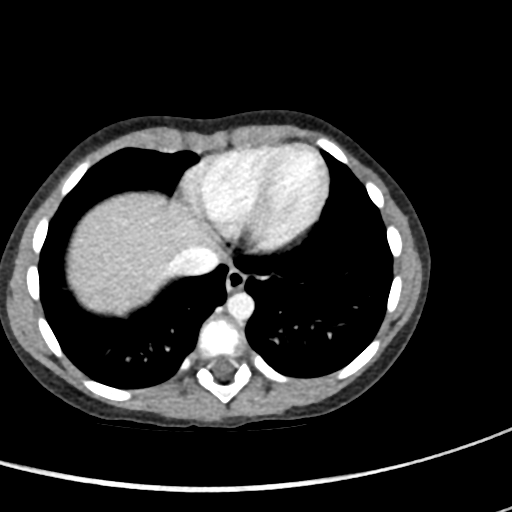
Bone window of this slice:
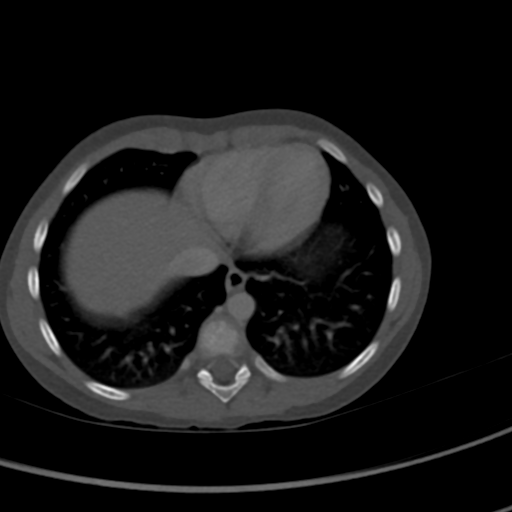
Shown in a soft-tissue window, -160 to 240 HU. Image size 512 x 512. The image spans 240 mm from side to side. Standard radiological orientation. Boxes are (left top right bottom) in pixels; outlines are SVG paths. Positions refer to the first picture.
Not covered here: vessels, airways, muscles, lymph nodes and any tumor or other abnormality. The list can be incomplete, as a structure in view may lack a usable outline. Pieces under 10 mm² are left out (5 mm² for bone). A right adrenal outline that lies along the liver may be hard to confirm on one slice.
Axial CT image, female aged 5, contrast given.
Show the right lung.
Outline M127 148L152 150L160 154L192 152L196 158L181 172L170 190L158 187L120 189L94 201L78 215L59 246L61 282L58 286L70 299L73 308L93 326L125 328L139 322L185 281L207 276L220 266L226 268L223 280L225 300L201 322L193 348L169 376L137 387L103 383L91 377L66 354L46 316L38 270L50 223L64 199L91 168Z with a hole M149 341L155 353L144 365L138 352L145 351Z with a hole M162 343L178 345L167 354L160 345Z with a hole M128 353L134 356V371L126 364H119Z.
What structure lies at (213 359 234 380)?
Spinal canal.
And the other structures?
Liver: outline M177 189L188 206L219 236L227 259L221 262L219 255L209 249L187 247L168 262L163 271V284L137 308L124 314L89 310L75 294L66 272V255L78 224L94 207L112 196L127 192H156L172 198Z
Heart: outline M277 142H304L315 148L328 171L327 192L315 223L294 246L272 253H246L224 239L189 204L181 192L180 183L184 172L197 165L203 156Z
Esophagus: (226 269 244 292)
Left lung: outline M326 153L350 171L379 212L391 254V282L377 330L349 362L321 375H288L275 369L246 336V327L256 310V300L246 290V283L250 278L260 282L276 278L301 286L306 283L283 275L270 264L286 259L305 266L315 258L311 246L307 252L304 250L321 222L330 197L332 177L324 157Z with a hole M314 317L332 323L345 321L349 325L335 328L330 342L325 335L326 324H317L315 332L311 333L309 323Z with a hole M280 326L284 327L290 339L289 346L283 341L276 346L267 339Z
Bones: (26 266 38 299); (32 218 47 252); (38 318 61 355); (62 163 88 193); outline M88 381L96 382L111 388L127 392L129 394V397L124 400H113L101 396L93 392L86 386L85 382Z; outline M243 364L247 366L250 372V376L237 392L225 402H223L210 390L203 386L200 383L197 376V373L203 368L210 373L212 380L216 384L221 386H228L235 381L234 377L240 366Z; outline M219 320H223L237 332L238 341L233 347L232 353H217L215 355H210L207 354L208 352L200 346L201 334L204 328L210 322H216Z; (254 356 285 381); (318 139 346 162); outline M376 341L378 342L377 349L368 361L353 373L345 377H339L340 372L344 368L368 346Z; (366 183 383 206); (387 227 401 255); (388 277 401 311)
Skin surface: outline M255 110L302 112L331 124L367 152L409 200L427 240L429 281L421 314L406 345L385 373L359 396L332 411L302 419L266 421L232 429H163L99 418L64 402L30 373L1 334V246L25 207L52 171L78 144L108 125L140 116L213 118Z